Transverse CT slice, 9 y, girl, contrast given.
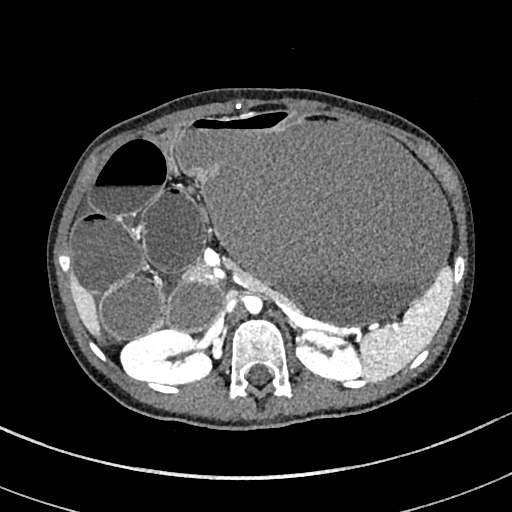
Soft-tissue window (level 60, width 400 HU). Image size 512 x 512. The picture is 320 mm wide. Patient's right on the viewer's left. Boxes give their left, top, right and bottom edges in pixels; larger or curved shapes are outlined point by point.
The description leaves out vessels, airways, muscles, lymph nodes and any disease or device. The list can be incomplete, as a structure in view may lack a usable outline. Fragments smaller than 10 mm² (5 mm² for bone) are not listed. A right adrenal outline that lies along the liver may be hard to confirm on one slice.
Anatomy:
- Spinal canal: outline (258, 364) (264, 366) (269, 375) (267, 381) (262, 384) (253, 383) (249, 375) (251, 368)
- Liver: outline (72, 273) (78, 284) (92, 298) (95, 308) (97, 324) (100, 331) (98, 335) (94, 335) (87, 328) (78, 312) (71, 290)
- Spleen: outline (446, 267) (450, 268) (452, 274) (450, 300) (431, 340) (392, 375) (380, 380) (365, 380) (360, 347) (362, 339) (368, 333) (381, 328) (397, 330) (407, 312)
- Stomach: outline (305, 112) (342, 115) (384, 132) (427, 169) (447, 202) (451, 242) (439, 272) (409, 305) (371, 323) (339, 326) (308, 315) (228, 252) (214, 228) (202, 196) (201, 184) (209, 175)
- Pancreas: outline (202, 262) (208, 266) (212, 274) (219, 281) (219, 283) (201, 279) (182, 279) (182, 276) (190, 267); outline (224, 256) (290, 301) (302, 312) (302, 314) (294, 315) (274, 298) (245, 285) (235, 273) (225, 266) (223, 260)
- Duodenum: outline (188, 281) (211, 283) (220, 289) (225, 299) (225, 307) (219, 317) (207, 327) (193, 332) (173, 328) (168, 323) (166, 317) (166, 306) (171, 292) (180, 284); outline (269, 110) (287, 110) (293, 112) (295, 117) (253, 141) (204, 175) (192, 177) (180, 166) (175, 156) (175, 147) (182, 132) (192, 120) (196, 118) (228, 120)
- Small intestine: outline (134, 138) (146, 140) (158, 148) (165, 162) (166, 185) (185, 192) (196, 203) (205, 222) (206, 242) (195, 262) (182, 270) (168, 272) (144, 258) (142, 237) (131, 241) (141, 255) (134, 273) (148, 278) (161, 290) (165, 297) (164, 317) (162, 324) (153, 331) (121, 339) (105, 329) (92, 294) (80, 283) (72, 263) (69, 235) (106, 159) (121, 144)
- Large intestine: outline (186, 121) (187, 123) (180, 131) (173, 145) (173, 156) (182, 175) (180, 178) (174, 178) (169, 173) (167, 161) (161, 149) (154, 142) (146, 138) (144, 135) (149, 132)
- Left adrenal gland: left=287, top=320, right=297, bottom=329
- Right kidney: outline (159, 331) (180, 332) (187, 334) (193, 340) (189, 347) (178, 347) (164, 352) (161, 356) (164, 361) (169, 363) (183, 362) (197, 353) (203, 353) (211, 361) (210, 371) (198, 380) (179, 384) (158, 383) (131, 377) (124, 369) (120, 359) (122, 349) (131, 342)
- Left kidney: outline (312, 329) (319, 330) (349, 343) (355, 349) (361, 362) (360, 376) (355, 379) (340, 381) (322, 377) (307, 369) (296, 355) (296, 338) (301, 333)
- Bones: left=59, top=256, right=69, bottom=270; left=90, top=343, right=105, bottom=360; left=149, top=384, right=177, bottom=393; outline (251, 320) (269, 322) (280, 334) (290, 387) (291, 395) (289, 397) (275, 394) (274, 371) (262, 362) (252, 364) (244, 373) (243, 377) (247, 382) (244, 389) (245, 395) (230, 396) (234, 335) (242, 324); left=344, top=380, right=365, bottom=388; left=411, top=351, right=427, bottom=367; left=454, top=258, right=463, bottom=282
- Skin surface: outline (219, 88) (303, 88) (371, 104) (421, 128) (451, 158) (463, 178) (471, 205) (475, 236) (473, 288) (465, 321) (447, 359) (422, 387) (389, 405) (359, 415) (228, 433) (140, 415) (115, 400) (80, 366) (58, 325) (46, 264) (50, 224) (64, 187) (85, 150) (107, 129) (170, 100)